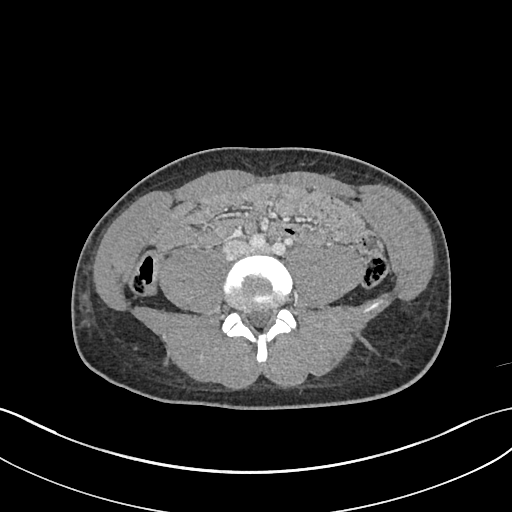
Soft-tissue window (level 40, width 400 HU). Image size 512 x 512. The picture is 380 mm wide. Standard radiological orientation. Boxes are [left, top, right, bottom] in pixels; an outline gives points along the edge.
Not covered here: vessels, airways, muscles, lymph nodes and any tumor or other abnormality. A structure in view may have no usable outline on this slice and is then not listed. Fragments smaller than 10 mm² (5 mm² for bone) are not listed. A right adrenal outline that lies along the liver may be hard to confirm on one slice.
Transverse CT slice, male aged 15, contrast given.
Structures:
The large intestine is at [128, 249, 163, 296]; [361, 254, 389, 288]; 10.4 cm². Small intestine: outline 255,183 310,188 343,200 363,217 367,229 376,233 385,251 362,255 350,244 327,242 308,245 289,236 269,242 269,220 266,216 260,218 256,232 246,234 242,226 237,226 225,238 207,246 187,243 163,251 150,244 158,225 177,204 202,200; 56.3 cm². Bones: outline 232,313 236,313 240,317 240,321 251,332 255,341 252,341 242,335 229,336 222,329 225,319; outline 253,255 269,256 283,265 290,275 292,282 291,289 288,293 284,295 277,293 273,289 271,282 260,274 246,275 243,278 240,287 232,286 228,293 225,291 224,286 226,284 228,274 233,266 238,261; [255, 296, 270, 301]; outline 282,309 286,309 292,315 295,321 295,326 291,328 288,332 276,334 270,340 267,339 265,341 267,356 264,361 258,361 256,357 258,351 258,337 263,334 266,334 269,331 275,323 278,312; [364, 304, 376, 311]. Skin surface: outline 230,146 244,149 313,148 343,154 388,172 414,190 431,208 447,245 451,303 441,348 429,368 416,381 390,395 356,403 289,409 234,409 152,399 106,380 82,360 72,330 72,287 80,254 95,225 125,193 157,169 196,152.